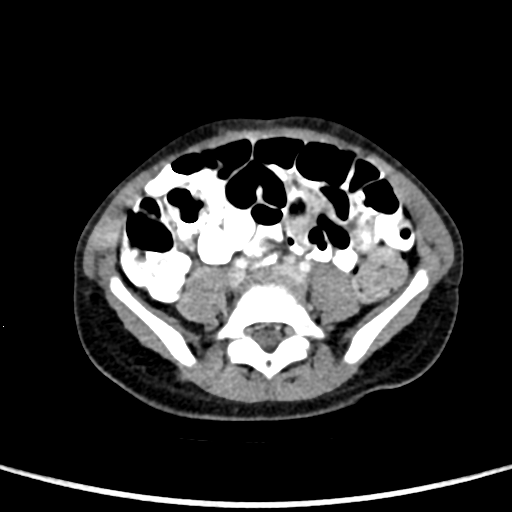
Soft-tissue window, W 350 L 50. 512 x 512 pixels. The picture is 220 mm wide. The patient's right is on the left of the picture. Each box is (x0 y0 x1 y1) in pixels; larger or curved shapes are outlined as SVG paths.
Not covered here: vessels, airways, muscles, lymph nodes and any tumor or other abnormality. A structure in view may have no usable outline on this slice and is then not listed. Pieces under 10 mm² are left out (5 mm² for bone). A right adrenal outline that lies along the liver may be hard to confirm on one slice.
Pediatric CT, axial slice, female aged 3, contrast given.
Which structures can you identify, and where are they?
[{"structure": "small bowel", "location": ["outline M260 135L338 144L372 161L386 176L409 216L415 235L414 246L405 250L382 238L351 274L331 263L290 253L257 268H250L244 256L226 265L200 264L192 267V258L178 249L176 234L161 201L154 194L145 193L144 187L180 154Z"]},
{"structure": "large bowel", "location": ["outline M143 194L158 199L174 234L177 250L190 258L189 270L181 291L171 302L159 301L143 286L132 283L120 262L126 212L130 204Z", "outline M381 240L405 253L409 266V276L403 285L390 296L371 305H365L359 301L355 294L352 278Z"]},
{"structure": "bone", "location": ["outline M113 280H118L142 306L174 329L181 336L193 359L190 364H184L180 362L170 352L157 334L115 295L111 288V283Z", "outline M256 286L283 288L320 331L319 335L307 339V347L301 358L290 362L272 375H267L249 364L232 360L228 353L231 341L220 333L241 298Z with a hole M259 321L286 323L292 327L294 333L273 352H265L244 333L248 325Z", "outline M420 272H423L426 276L427 282L425 286L387 322L373 339L365 352L357 360L352 362L348 361L346 354L356 333L390 306L406 290L414 277Z"]},
{"structure": "body surface (skin)", "location": ["outline M282 116H315L364 136L402 164L441 203L457 229L463 250L459 301L449 338L435 362L412 381L325 415L289 421H198L151 408L104 375L86 353L78 335L72 294L74 258L82 231L102 201L139 164L189 130L224 118L273 119Z"]}]